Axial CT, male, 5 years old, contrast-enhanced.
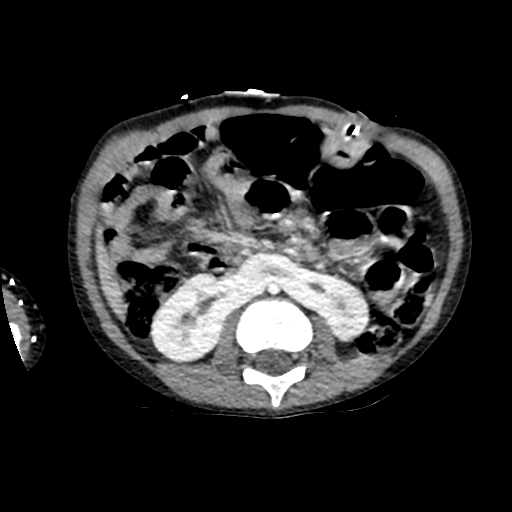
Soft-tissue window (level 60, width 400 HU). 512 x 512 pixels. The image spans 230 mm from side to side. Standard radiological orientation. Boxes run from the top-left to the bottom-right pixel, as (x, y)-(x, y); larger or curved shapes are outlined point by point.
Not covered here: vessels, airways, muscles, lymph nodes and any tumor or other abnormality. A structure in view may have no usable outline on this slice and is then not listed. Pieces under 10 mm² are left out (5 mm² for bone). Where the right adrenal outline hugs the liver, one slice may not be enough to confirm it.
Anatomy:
- Liver: outline (97, 224) (99, 225) (101, 243) (109, 261) (121, 301) (123, 310) (122, 321) (114, 313) (100, 282) (95, 245) (95, 234); area 2.1 cm²
- Small bowel: outline (199, 124) (212, 126) (219, 139) (207, 141) (189, 156) (202, 188) (202, 193) (193, 199) (195, 209) (176, 221) (150, 223) (155, 201) (150, 199) (135, 207) (131, 218) (144, 226) (130, 237) (136, 247) (168, 239) (173, 242) (159, 261) (120, 257) (112, 264) (104, 245) (100, 220) (103, 186) (131, 155) (147, 144); outline (187, 238) (192, 238) (212, 244) (232, 242) (237, 244) (239, 248) (229, 261) (225, 271) (220, 273) (210, 272) (200, 267) (200, 260) (197, 257) (188, 256) (183, 253) (182, 244); outline (218, 146) (224, 147) (253, 173) (274, 180) (299, 196) (276, 219) (262, 220) (250, 227) (238, 226) (223, 194) (201, 173) (202, 167); outline (388, 206) (405, 207) (411, 215) (409, 233) (400, 245) (397, 247) (378, 245) (362, 255) (344, 259) (335, 259) (330, 254) (321, 225) (323, 215) (346, 210) (361, 210) (375, 214); outline (379, 258) (394, 261) (402, 269) (406, 277) (403, 287) (393, 302) (387, 307) (382, 308) (374, 304) (363, 284) (364, 268) (373, 260); area 39.0 cm²
- Large bowel: outline (123, 258) (151, 264) (173, 262) (182, 271) (181, 282) (154, 313) (150, 333) (145, 341) (132, 337) (125, 326) (124, 305) (115, 274) (115, 264); outline (246, 113) (291, 114) (316, 121) (324, 129) (321, 140) (323, 157) (339, 168) (352, 166) (372, 144) (381, 144) (396, 157) (418, 168) (425, 178) (425, 185) (409, 205) (324, 212) (308, 195) (277, 179) (256, 173) (226, 147) (219, 134) (219, 121) (227, 116); outline (417, 226) (427, 228) (428, 241) (436, 261) (431, 273) (431, 290) (425, 311) (416, 325) (403, 331) (395, 347) (376, 355) (362, 355) (355, 348) (357, 337) (391, 308) (410, 279) (410, 273) (397, 262) (396, 253) (408, 233); area 38.9 cm²
- Kidneys: outline (260, 253) (283, 256) (297, 266) (339, 278) (355, 287) (363, 295) (368, 308) (368, 319) (363, 329) (349, 339) (339, 338) (323, 317) (298, 302) (277, 283) (270, 282) (262, 292) (226, 315) (217, 342) (201, 357) (176, 361) (156, 348) (152, 340) (154, 317) (188, 279) (208, 273) (224, 280) (247, 259); area 21.7 cm²
- Stomach: outline (338, 129) (353, 132) (363, 138) (366, 142) (366, 146) (359, 157) (354, 162) (347, 165) (337, 165) (331, 162) (324, 152) (324, 143) (326, 137) (329, 133); area 2.4 cm²
- Bone: (11, 323)-(21, 346); outline (263, 300) (289, 302) (306, 317) (311, 326) (312, 335) (311, 340) (304, 348) (298, 351) (289, 351) (268, 347) (251, 353) (240, 345) (236, 331) (242, 314) (251, 304); outline (298, 366) (305, 367) (304, 376) (299, 381) (292, 383) (286, 389) (281, 396) (279, 404) (277, 406) (274, 406) (272, 404) (272, 397) (264, 387) (260, 384) (248, 384) (245, 382) (243, 377) (243, 372) (246, 368) (250, 368) (266, 375) (276, 377) (281, 376)
- Body surface (skin): outline (1, 277) (9, 278) (21, 285) (31, 296) (40, 312) (44, 325) (44, 342) (40, 352) (32, 358) (25, 356) (21, 352) (14, 338) (6, 312) (1, 303) (1, 299) (3, 298); outline (240, 90) (253, 95) (264, 92) (318, 98) (387, 126) (407, 128) (422, 134) (436, 144) (452, 164) (469, 211) (471, 249) (463, 290) (450, 319) (430, 346) (408, 367) (381, 385) (346, 401) (288, 417) (213, 413) (173, 400) (139, 381) (119, 366) (90, 333) (77, 305) (68, 267) (70, 201) (80, 172) (99, 138) (115, 124) (132, 116) (191, 98)